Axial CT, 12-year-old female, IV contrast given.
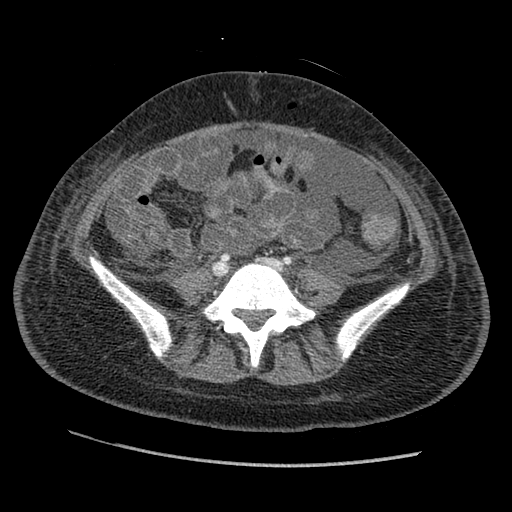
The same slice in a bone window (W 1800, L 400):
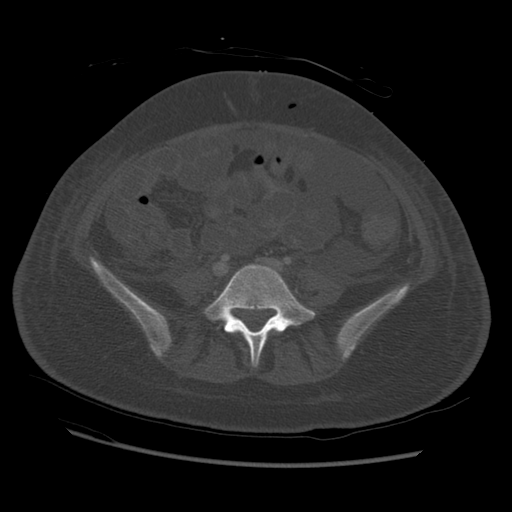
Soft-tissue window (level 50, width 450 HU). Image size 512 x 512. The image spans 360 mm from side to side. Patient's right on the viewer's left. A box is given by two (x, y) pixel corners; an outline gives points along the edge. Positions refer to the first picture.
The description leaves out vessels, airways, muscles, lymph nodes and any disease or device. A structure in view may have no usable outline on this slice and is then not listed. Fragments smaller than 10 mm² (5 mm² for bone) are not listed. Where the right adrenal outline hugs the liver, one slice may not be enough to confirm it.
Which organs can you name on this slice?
Large intestine and small intestine.
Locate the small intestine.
Outline (208, 152) (221, 159) (226, 176) (234, 171) (257, 169) (271, 178) (282, 178) (295, 188) (333, 199) (339, 207) (341, 229) (325, 245) (313, 251) (294, 250) (279, 239) (273, 239) (248, 257) (238, 257) (228, 251) (208, 251) (201, 240) (205, 218) (203, 194) (187, 188) (177, 177) (184, 164); 51.9 cm².
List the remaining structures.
Large intestine: outline (142, 192) (148, 194) (161, 210) (170, 227) (166, 248) (148, 257) (137, 255) (123, 247) (110, 233) (104, 221) (104, 208) (107, 204) (133, 198); (251, 145)-(315, 177); (360, 212)-(396, 249); 28.4 cm²
Bones: outline (90, 258) (93, 258) (130, 291) (164, 317) (171, 340) (166, 349) (161, 352) (161, 355) (156, 355) (151, 348) (149, 337) (134, 314) (123, 302) (115, 297) (104, 284) (93, 268); outline (249, 264) (273, 268) (296, 300) (315, 314) (311, 318) (301, 319) (298, 325) (289, 325) (281, 332) (273, 329) (269, 331) (256, 366) (252, 365) (249, 346) (243, 335) (239, 331) (225, 331) (223, 319) (210, 319) (204, 312) (223, 291) (232, 276) with a hole (263, 305) (273, 305) (277, 314) (266, 321) (258, 331) (250, 330) (245, 323) (235, 321) (230, 316) (230, 312) (236, 307) (248, 306) (254, 309); outline (405, 285) (408, 287) (403, 296) (396, 303) (393, 303) (382, 312) (371, 323) (371, 325) (355, 341) (355, 346) (350, 351) (349, 355) (343, 358) (343, 351) (338, 343) (338, 334) (344, 324) (355, 313) (386, 294)
Skin surface: outline (228, 71) (290, 74) (340, 92) (390, 130) (424, 164) (446, 193) (467, 234) (485, 283) (489, 330) (481, 355) (469, 375) (437, 403) (403, 417) (362, 427) (324, 427) (296, 433) (230, 431) (151, 417) (109, 405) (51, 377) (27, 350) (14, 311) (14, 279) (44, 206) (61, 177) (86, 150) (157, 93) (195, 76)